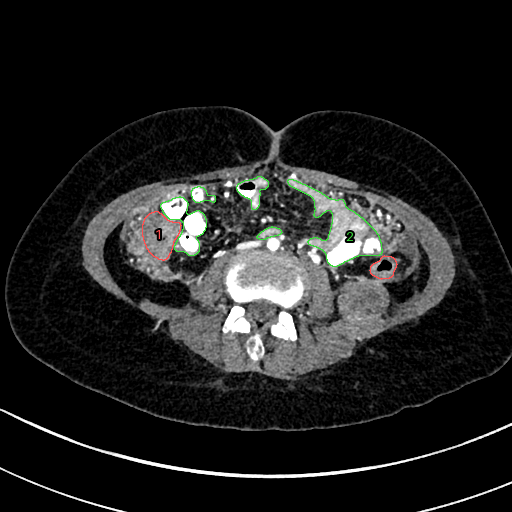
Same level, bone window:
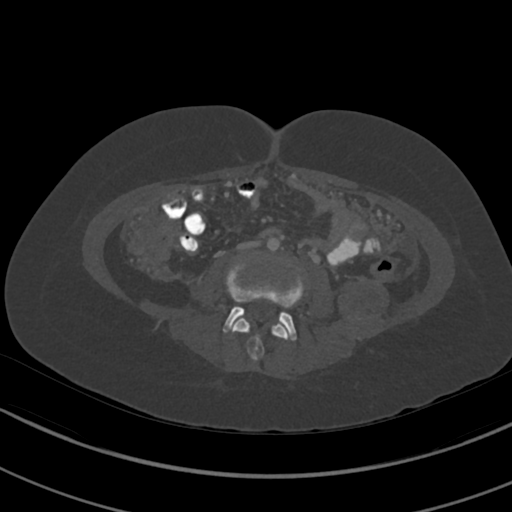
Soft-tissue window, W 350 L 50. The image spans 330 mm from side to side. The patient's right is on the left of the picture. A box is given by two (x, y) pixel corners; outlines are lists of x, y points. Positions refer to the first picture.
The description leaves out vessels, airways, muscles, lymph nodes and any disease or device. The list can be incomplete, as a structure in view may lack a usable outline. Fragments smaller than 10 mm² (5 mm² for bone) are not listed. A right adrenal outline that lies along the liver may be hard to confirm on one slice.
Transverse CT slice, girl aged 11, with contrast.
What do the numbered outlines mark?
1: large bowel
2: small bowel
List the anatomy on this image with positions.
Small bowel at outline (179, 196) (183, 197) (187, 201) (188, 205) (186, 212) (188, 214) (199, 210) (204, 214) (206, 219) (205, 230) (202, 234) (196, 237) (199, 242) (199, 251) (194, 255) (188, 255) (183, 251) (176, 251) (174, 249) (174, 245) (182, 231) (183, 223) (179, 219) (169, 219) (163, 213) (160, 207) (162, 202); outline (197, 186) (203, 187) (208, 195) (214, 195) (215, 201) (212, 202) (209, 200) (204, 200) (200, 202) (195, 202) (192, 199) (190, 191) (192, 188); outline (257, 176) (261, 176) (266, 179) (268, 181) (268, 186) (265, 189) (261, 189) (259, 191) (259, 205) (256, 209) (252, 209) (251, 201) (248, 198) (241, 195) (237, 191) (236, 186) (238, 183) (244, 180) (252, 179); (256, 226)-(282, 239); outline (288, 179) (305, 184) (329, 198) (343, 199) (349, 209) (362, 217) (376, 231) (381, 242) (381, 254) (359, 255) (337, 266) (330, 265) (325, 253) (308, 244) (307, 241) (313, 237) (322, 240) (328, 237) (332, 214) (327, 210) (315, 217) (313, 215) (315, 209) (313, 199) (290, 186) (287, 182). Large bowel at outline (154, 211) (158, 211) (168, 220) (179, 222) (181, 225) (179, 233) (173, 242) (171, 252) (164, 260) (158, 259) (148, 251) (142, 236) (142, 224) (144, 218) (149, 213); outline (384, 255) (393, 257) (397, 264) (391, 277) (381, 279) (372, 275) (369, 270) (370, 266) (378, 261). The bone is at outline (237, 305) (243, 309) (243, 317) (249, 324) (249, 330) (247, 332) (224, 330) (224, 325) (230, 311) (233, 307); outline (232, 272) (236, 273) (237, 283) (242, 288) (269, 285) (280, 291) (285, 291) (299, 282) (302, 286) (301, 296) (288, 307) (285, 307) (279, 303) (263, 297) (238, 302) (232, 297) (227, 286) (228, 276); outline (256, 335) (265, 347) (265, 355) (258, 359) (252, 358) (245, 348) (247, 338) (249, 336); outline (281, 312) (286, 312) (293, 321) (295, 329) (294, 339) (285, 339) (278, 337) (272, 332) (272, 327) (278, 321) (278, 317). The body surface (skin) is at outline (190, 106) (237, 108) (276, 127) (323, 110) (358, 112) (398, 124) (434, 145) (469, 182) (510, 257) (510, 361) (491, 375) (426, 405) (364, 425) (298, 433) (249, 433) (195, 427) (144, 413) (77, 385) (35, 359) (15, 336) (3, 298) (10, 260) (26, 227) (78, 160) (107, 136) (150, 114).